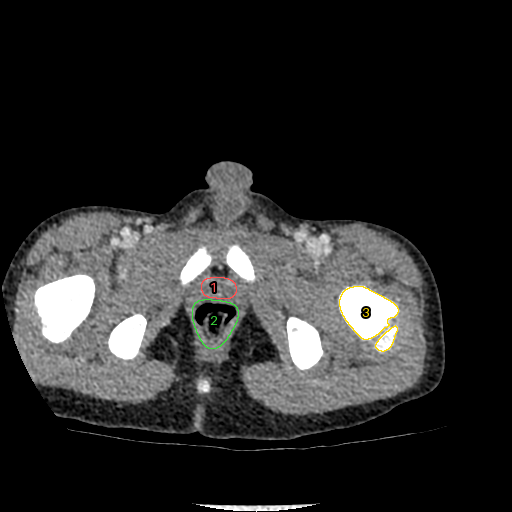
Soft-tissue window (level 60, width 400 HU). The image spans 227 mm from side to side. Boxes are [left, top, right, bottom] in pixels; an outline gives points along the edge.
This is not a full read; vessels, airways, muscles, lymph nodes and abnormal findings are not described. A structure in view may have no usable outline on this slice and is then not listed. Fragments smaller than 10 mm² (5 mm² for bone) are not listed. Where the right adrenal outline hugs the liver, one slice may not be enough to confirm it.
Axial CT, 4-year-old boy, contrast-enhanced.
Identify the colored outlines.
1: prostate gland
2: rectum
3: upper left femur
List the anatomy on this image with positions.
[{"structure": "rectum", "location": ["[192, 299, 238, 348]"]},
{"structure": "prostate gland", "location": ["[201, 277, 236, 298]"]},
{"structure": "upper right femur", "location": ["outline 75,275 86,275 93,280 94,292 91,307 70,335 55,343 42,333 42,319 38,313 35,294 44,285"]},
{"structure": "upper left femur", "location": ["[339, 286, 398, 339]", "[375, 325, 397, 351]"]},
{"structure": "remaining bones", "location": ["[108, 314, 146, 359]", "outline 200,248 205,249 210,256 211,260 209,264 193,279 183,284 180,278 181,271 187,261", "[226, 245, 254, 280]", "[286, 317, 323, 369]"]},
{"structure": "body surface (skin)", "location": ["outline 223,163 244,168 263,194 293,214 320,220 358,220 376,224 401,235 420,252 435,280 443,324 443,369 437,383 428,392 365,423 278,442 99,427 69,419 48,403 23,361 1,302 1,277 22,242 47,218 72,208 111,206 141,211 163,210 197,188 214,167"]}]